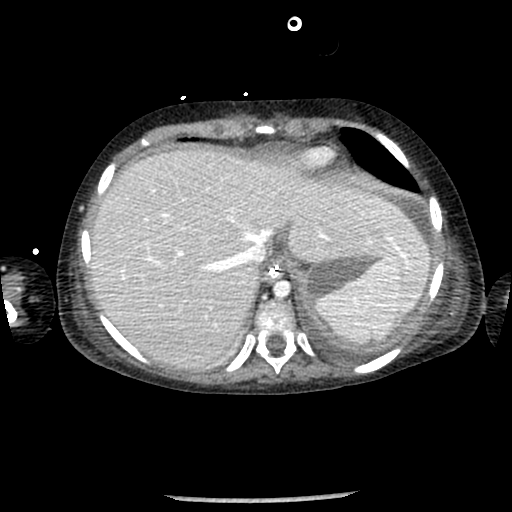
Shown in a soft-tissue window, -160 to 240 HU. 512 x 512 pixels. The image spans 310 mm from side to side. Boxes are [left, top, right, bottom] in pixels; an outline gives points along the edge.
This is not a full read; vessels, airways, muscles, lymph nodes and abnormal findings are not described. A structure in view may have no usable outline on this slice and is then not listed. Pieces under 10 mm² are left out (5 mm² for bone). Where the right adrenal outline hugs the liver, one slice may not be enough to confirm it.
Transverse CT slice, 8-year-old girl, contrast-enhanced.
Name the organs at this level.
Spinal canal, left lung, heart, esophagus, liver and spleen.
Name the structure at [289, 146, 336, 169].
Heart.
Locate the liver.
Outline 190,149 297,166 315,180 365,190 393,205 414,223 429,252 428,275 416,304 396,325 404,293 404,269 396,255 360,256 325,263 307,261 291,251 292,227 286,224 273,233 265,258 259,265 259,285 253,302 236,336 218,359 203,367 185,370 162,364 146,355 110,321 94,297 91,286 94,222 106,191 123,170 157,153.
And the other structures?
- Spinal canal: [266, 333, 286, 353]
- Left lung: outline 342,128 361,130 375,139 411,175 417,185 417,189 414,191 393,185 363,168 355,160 350,150 342,141 340,133
- Esophagus: [262, 257, 287, 283]
- Spleen: outline 384,258 394,258 400,268 401,293 393,325 389,333 380,340 365,344 350,342 327,324 314,304 322,296 357,278
- Bones: [4, 300, 17, 322]; [81, 231, 90, 262]; [98, 165, 114, 193]; outline 101,316 106,318 112,324 138,351 140,355 145,359 145,361 142,361 132,355 114,339 103,324 100,317; outline 249,334 251,334 255,340 248,356 239,367 234,370 228,371 227,368 241,351 246,341 246,337; [256, 126, 273, 133]; outline 267,311 282,314 286,319 282,324 283,327 281,329 275,327 273,329 268,330 268,333 265,337 265,346 268,351 267,355 269,357 279,358 285,354 284,350 286,347 286,337 284,335 284,330 289,330 292,332 293,343 295,346 295,350 280,367 277,373 274,367 256,350 258,346 258,336 260,332 266,328 265,326 262,326 260,324 260,317 262,313; [297, 333, 312, 355]; outline 396,349 399,350 398,353 381,367 368,372 358,372 355,370 357,367 367,364; outline 378,134 384,136 398,147 407,161 406,166 384,145 377,137; outline 440,264 443,268 442,277 437,292 432,298 429,294 430,285 435,270; [430, 198, 441, 230]
- Skin surface: outline 295,98 344,98 365,102 396,117 429,147 459,194 485,275 491,280 510,280 510,298 495,332 476,333 448,353 373,381 282,395 228,395 169,389 98,365 78,351 58,328 54,327 35,341 25,342 16,337 1,302 1,257 27,257 46,268 54,265 76,192 98,155 121,130 150,112 182,102